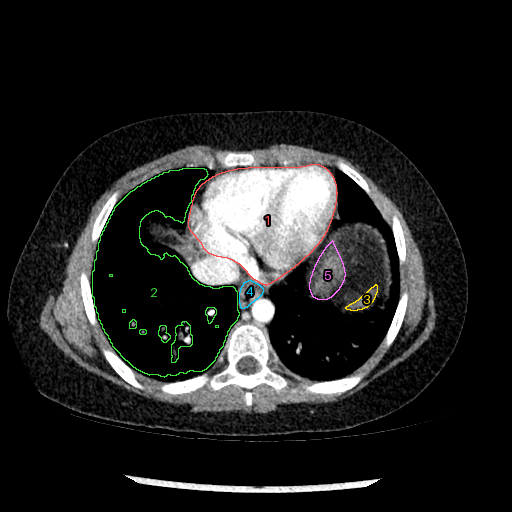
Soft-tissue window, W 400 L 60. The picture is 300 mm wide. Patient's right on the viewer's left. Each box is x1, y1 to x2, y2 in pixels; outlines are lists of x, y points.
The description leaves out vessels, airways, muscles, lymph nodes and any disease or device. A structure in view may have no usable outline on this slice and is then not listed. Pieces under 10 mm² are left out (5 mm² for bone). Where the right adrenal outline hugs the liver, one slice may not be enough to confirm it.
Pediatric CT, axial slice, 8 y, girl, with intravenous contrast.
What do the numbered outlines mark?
1: heart
2: right lung
3: spleen
4: esophagus
5: stomach
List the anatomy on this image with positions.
Right lung: outline [182, 168, 204, 168, 208, 174, 195, 186, 184, 221, 182, 223, 165, 217, 157, 210, 152, 211, 140, 222, 140, 241, 151, 254, 161, 259, 166, 252, 175, 255, 200, 284, 213, 288, 233, 286, 237, 291, 239, 315, 227, 332, 215, 360, 206, 369, 164, 377, 136, 369, 112, 346, 94, 306, 92, 271, 100, 235, 114, 207, 147, 180] with a hole [208, 307, 216, 310, 209, 323, 205, 313] with a hole [183, 321, 190, 326, 192, 343, 180, 346, 178, 357, 172, 362, 175, 328] with a hole [161, 325, 166, 327, 165, 332, 170, 336, 165, 342, 158, 334]; about 60.0 cm² on this slice
Left lung: outline [296, 273, 300, 273, 305, 290, 300, 294, 327, 310, 324, 324, 338, 332, 345, 329, 349, 333, 364, 332, 376, 323, 388, 306, 395, 281, 397, 292, 393, 316, 381, 338, 377, 339, 375, 348, 359, 364, 345, 365, 330, 375, 322, 371, 322, 366, 316, 371, 312, 371, 308, 364, 291, 369, 282, 360, 270, 338, 270, 326, 276, 315, 276, 304, 270, 291, 289, 286, 289, 278] with a hole [291, 333, 304, 346, 299, 356, 293, 352, 295, 343, 288, 345, 285, 341] with a hole [336, 349, 343, 351, 350, 359, 347, 364, 340, 356, 335, 356]; outline [337, 172, 341, 172, 350, 178, 366, 194, 379, 213, 391, 235, 392, 242, 394, 244, 396, 259, 395, 270, 390, 256, 388, 242, 380, 228, 376, 224, 365, 219, 345, 219, 340, 214, 338, 203, 338, 180, 336, 178]; about 26.1 cm² on this slice
Heart: outline [310, 164, 325, 167, 334, 178, 337, 193, 333, 215, 327, 231, 313, 250, 271, 283, 262, 284, 233, 260, 208, 253, 190, 231, 188, 219, 194, 194, 212, 176, 237, 168]; about 44.7 cm² on this slice
Esophagus: x1=239 y1=280 x2=263 y2=308; about 1.7 cm² on this slice
Liver: outline [156, 223, 168, 223, 184, 230, 199, 243, 205, 255, 192, 264, 188, 264, 187, 261, 177, 251, 150, 234, 150, 226]; about 4.1 cm² on this slice
Spleen: outline [375, 284, 377, 285, 377, 292, 373, 301, 367, 307, 357, 310, 350, 310, 345, 308, 346, 306, 357, 300]; about 1.3 cm² on this slice
Stomach: x1=309 y1=240 x2=345 y2=299; about 5.0 cm² on this slice
Skeleton: outline [82, 274, 85, 275, 89, 284, 95, 320, 93, 323, 89, 320, 83, 305, 80, 284, 80, 278]; outline [114, 194, 116, 195, 115, 201, 111, 210, 98, 236, 93, 240, 92, 231, 96, 218, 107, 201]; outline [105, 351, 111, 352, 131, 370, 134, 379, 140, 385, 140, 387, 132, 385, 126, 381, 113, 368, 106, 358, 104, 352]; outline [201, 376, 206, 378, 205, 382, 201, 386, 189, 392, 171, 394, 162, 389, 165, 385, 182, 382]; outline [245, 325, 256, 327, 266, 339, 267, 360, 265, 365, 272, 373, 285, 381, 286, 384, 282, 388, 277, 390, 266, 383, 261, 383, 251, 388, 236, 384, 228, 384, 219, 389, 214, 389, 211, 386, 210, 383, 214, 377, 226, 370, 230, 364, 228, 348, 232, 334, 237, 328] with a hole [248, 354, 255, 357, 262, 366, 259, 372, 248, 376, 238, 373, 235, 369, 235, 363, 243, 355]; x1=224 y1=154 x2=253 y2=165; x1=245 y1=392 x2=251 y2=405; x1=307 y1=377 x2=359 y2=393; outline [341, 163, 354, 170, 362, 177, 367, 184, 368, 191, 357, 183, 340, 167]; outline [404, 294, 407, 296, 407, 303, 403, 319, 395, 337, 388, 344, 388, 331, 394, 318, 398, 304]; x1=393 y1=217 x2=406 y2=260
Outer skin contour: outline [269, 110, 319, 112, 356, 122, 400, 150, 434, 191, 459, 241, 467, 274, 463, 326, 441, 370, 420, 393, 394, 412, 359, 427, 330, 433, 232, 436, 168, 431, 97, 419, 48, 398, 34, 382, 16, 343, 8, 314, 8, 297, 20, 255, 66, 169, 93, 142, 128, 124, 182, 113]